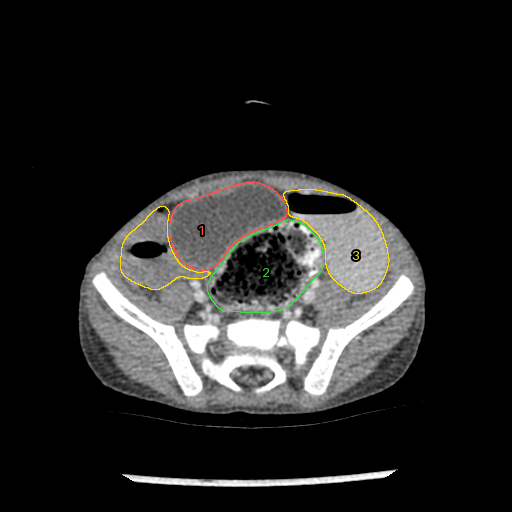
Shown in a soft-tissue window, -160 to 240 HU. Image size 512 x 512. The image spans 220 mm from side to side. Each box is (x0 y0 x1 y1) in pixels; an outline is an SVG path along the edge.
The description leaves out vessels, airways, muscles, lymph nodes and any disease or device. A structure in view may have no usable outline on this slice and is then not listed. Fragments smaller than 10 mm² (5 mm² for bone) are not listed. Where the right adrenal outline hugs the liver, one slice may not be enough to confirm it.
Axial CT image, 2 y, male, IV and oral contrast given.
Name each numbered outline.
1: urinary bladder
2: large intestine
3: small intestine
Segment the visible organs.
Small intestine at outline M159 206H165L169 211L167 236L175 257L190 270L210 272L207 276L202 278L180 276L159 289H150L123 275L120 269V256L124 239Z; outline M298 189L343 194L374 218L383 234L389 259L385 275L377 287L353 293L330 276L325 264L324 245L319 236L301 219L288 214L283 193Z. Large intestine: outline M287 219L304 224L320 242L323 252L321 271L283 309L240 312L218 308L207 292V283L228 253L243 238Z. Urinary bladder: outline M244 182H259L276 191L285 203L286 216L240 238L209 269H195L183 263L174 251L169 235L170 218L175 207L183 201Z. Bones: outline M101 273L130 303L144 314L161 324L173 327L176 337L201 382V389L197 393L187 395L178 382L166 355L156 341L112 309L93 282L94 278Z; outline M208 324L214 326L217 329V335L214 338L210 337L205 343L203 351L198 353L190 347L184 333V327L186 325L201 326Z; outline M246 354L252 357H267L274 360L285 373V379L281 383L269 389L257 391L267 385L275 377L274 371L269 366L261 363L240 364L228 374L230 379L239 388L238 390H235L219 382L208 373H206L202 367L203 361L205 359L215 366H220L229 356H240Z; outline M250 319L278 321V340L282 337L288 338L286 328L291 321L298 322L310 328H316L319 332V337L317 342L305 354L304 361L298 363L296 361V350L289 342L283 345H278L276 342L269 349H261L255 346H239L228 337L227 330L230 324Z; outline M403 275L413 286L411 292L393 310L357 333L344 346L322 393L312 394L306 390L305 379L322 351L328 332L331 329L345 328L367 313Z. Skin surface at outline M228 170H285L305 174L372 206L401 231L421 266L425 284V319L413 360L392 385L328 411L258 417L204 415L174 409L121 393L96 376L84 355L78 331L80 287L90 261L127 221L169 190L199 176Z.